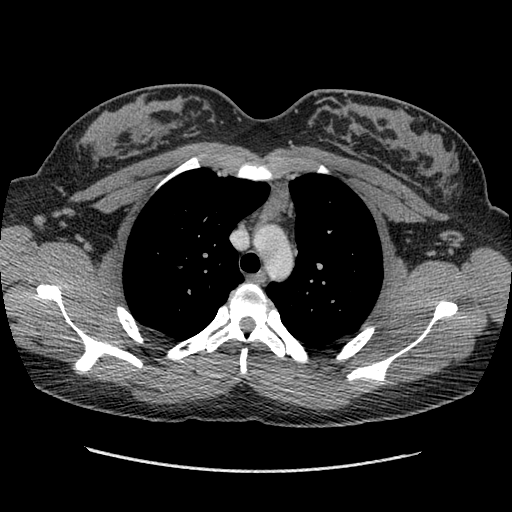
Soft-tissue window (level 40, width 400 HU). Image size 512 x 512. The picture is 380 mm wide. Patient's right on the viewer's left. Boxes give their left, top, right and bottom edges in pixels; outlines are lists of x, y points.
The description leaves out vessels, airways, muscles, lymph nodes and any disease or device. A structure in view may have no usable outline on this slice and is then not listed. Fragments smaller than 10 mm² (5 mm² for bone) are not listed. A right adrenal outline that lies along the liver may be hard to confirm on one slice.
Axial CT, 14-year-old female, IV and oral contrast given.
Structures:
[{"structure": "spinal canal", "location": ["left=239, top=318, right=253, bottom=331"]},
{"structure": "right lung", "location": ["outline (199, 168) (206, 168) (219, 178) (230, 176) (253, 182) (255, 208) (241, 218) (227, 236) (233, 247) (233, 265) (242, 280) (229, 291) (213, 318) (200, 331) (178, 339) (141, 323) (132, 314) (124, 292) (124, 259) (134, 224) (150, 199) (173, 178)"], "area": "85.7 cm²"},
{"structure": "left lung", "location": ["outline (306, 174) (324, 174) (338, 180) (364, 204) (379, 239) (383, 272) (377, 297) (359, 326) (350, 333) (316, 345) (298, 339) (288, 330) (274, 302) (275, 284) (281, 284) (290, 277) (298, 255) (296, 208) (289, 185) with a hole (317, 261) (324, 265) (320, 270) (315, 267)"], "area": "72.4 cm²"},
{"structure": "thymus", "location": ["outline (279, 180) (283, 180) (287, 185) (289, 204) (285, 210) (275, 217) (261, 222) (259, 219) (264, 204) (274, 190)"], "area": "4.1 cm²"},
{"structure": "esophagus", "location": ["left=245, top=269, right=266, bottom=283"], "area": "1.2 cm²"},
{"structure": "right breast", "location": ["outline (170, 85) (196, 85) (221, 95) (243, 116) (245, 129) (232, 137) (188, 142) (158, 151) (68, 190) (54, 190) (44, 183) (42, 170) (48, 158) (78, 122) (124, 95)"], "area": "63.7 cm²"},
{"structure": "left breast", "location": ["outline (322, 91) (394, 100) (419, 110) (448, 128) (470, 150) (476, 161) (483, 177) (483, 201) (466, 212) (444, 211) (380, 167) (294, 139) (288, 131) (287, 117) (303, 98)"], "area": "71.6 cm²"},
{"structure": "bones", "location": ["outline (40, 285) (54, 285) (60, 289) (64, 311) (69, 320) (84, 334) (96, 341) (107, 343) (119, 350) (131, 354) (141, 362) (141, 367) (138, 367) (125, 359) (104, 352) (96, 358) (90, 368) (85, 371) (79, 370) (75, 365) (86, 351) (85, 344) (79, 334) (66, 321) (61, 308) (56, 301) (48, 298) (37, 299) (37, 288)", "outline (119, 307) (123, 308) (132, 317) (137, 328) (137, 331) (142, 339) (141, 342) (131, 337) (124, 329) (117, 314) (117, 310)", "outline (192, 158) (195, 158) (197, 160) (198, 166) (180, 171) (161, 184) (159, 184) (177, 168)", "outline (233, 298) (241, 298) (252, 304) (260, 303) (266, 309) (266, 314) (275, 310) (282, 325) (302, 347) (305, 359) (297, 360) (289, 353) (280, 357) (259, 339) (250, 340) (250, 334) (256, 324) (249, 315) (242, 317) (238, 324) (245, 340) (230, 338) (212, 351) (204, 348) (202, 351) (198, 350) (179, 359) (171, 358) (168, 355) (174, 347) (206, 328) (220, 308) (225, 306) (229, 313) with a hole (228, 318) (231, 321) (209, 339) (208, 334) (224, 324) with a hole (268, 325) (283, 339) (285, 347) (268, 329)", "outline (245, 284) (256, 285) (264, 295) (265, 301) (263, 301) (259, 295) (252, 290) (245, 289) (239, 293) (236, 293) (238, 289)", "left=238, top=165, right=271, bottom=179", "left=239, top=349, right=247, bottom=372", "left=318, top=166, right=326, bottom=172", "outline (369, 328) (371, 328) (373, 331) (367, 341) (354, 354) (343, 359) (338, 359) (338, 356) (344, 347) (360, 333)", "outline (442, 301) (454, 303) (457, 307) (455, 313) (450, 316) (438, 318) (430, 326) (429, 330) (422, 339) (406, 351) (396, 356) (388, 364) (382, 380) (376, 380) (365, 377) (358, 377) (351, 380) (348, 377) (348, 375) (354, 370) (386, 360) (415, 342) (423, 334) (430, 324) (434, 316) (436, 306)"]},
{"structure": "skin surface", "location": ["outline (160, 84) (210, 86) (256, 118) (275, 116) (314, 90) (359, 90) (413, 104) (453, 128) (479, 160) (490, 199) (510, 220) (510, 294) (491, 354) (470, 392) (439, 407) (396, 419) (337, 427) (287, 427) (258, 421) (188, 419) (166, 422) (113, 415) (68, 403) (40, 389) (20, 354) (1, 294) (1, 217) (8, 193) (17, 179) (31, 174) (42, 164) (61, 134) (87, 111) (125, 92)"]}]